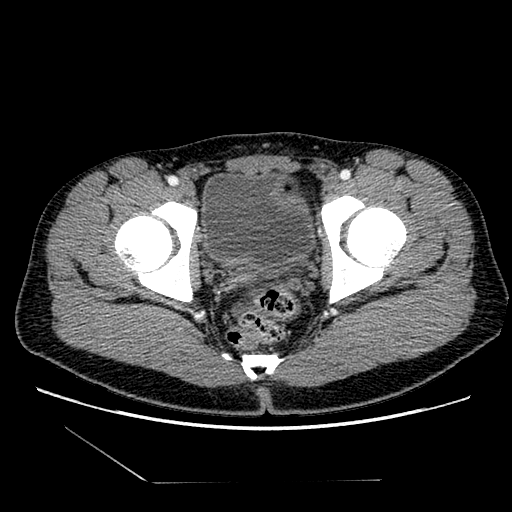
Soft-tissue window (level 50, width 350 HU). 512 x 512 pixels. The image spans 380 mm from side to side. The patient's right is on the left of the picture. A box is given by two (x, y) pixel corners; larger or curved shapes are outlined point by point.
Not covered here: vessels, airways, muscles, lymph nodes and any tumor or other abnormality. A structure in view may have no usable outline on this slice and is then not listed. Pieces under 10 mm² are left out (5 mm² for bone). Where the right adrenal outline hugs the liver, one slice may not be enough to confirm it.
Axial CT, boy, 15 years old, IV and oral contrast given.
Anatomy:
[{"structure": "right femoral head", "location": ["(115, 217)-(171, 271)"]},
{"structure": "urinary bladder", "location": ["outline (221, 172) (269, 174) (286, 186) (309, 218) (314, 234) (313, 246) (304, 259) (287, 269) (272, 269) (217, 262) (208, 256) (202, 231) (204, 188) (213, 175)"]},
{"structure": "large intestine", "location": ["outline (267, 283) (278, 284) (292, 291) (300, 304) (299, 315) (288, 325) (286, 335) (277, 343) (249, 352) (235, 351) (227, 345) (224, 338) (226, 315) (243, 294)"]},
{"structure": "left femoral head", "location": ["outline (373, 208) (384, 209) (393, 213) (405, 230) (405, 240) (398, 252) (389, 263) (379, 266) (362, 262) (351, 252) (348, 246) (348, 236) (352, 221) (362, 212)"]},
{"structure": "other bones", "location": ["outline (167, 202) (182, 204) (196, 213) (195, 227) (189, 249) (188, 267) (191, 298) (188, 301) (175, 299) (146, 287) (140, 282) (137, 275) (139, 272) (147, 272) (157, 268) (165, 260) (170, 260) (180, 249) (177, 231) (164, 219) (159, 219) (152, 213) (156, 208)", "outline (245, 355) (275, 355) (280, 361) (271, 373) (268, 373) (263, 365) (253, 365) (251, 367) (251, 370) (256, 376) (253, 379) (246, 374) (242, 366) (242, 358)", "outline (346, 195) (359, 200) (363, 204) (363, 209) (354, 212) (342, 222) (339, 230) (339, 246) (348, 257) (352, 258) (354, 256) (369, 266) (381, 266) (383, 272) (377, 281) (337, 300) (330, 290) (332, 254) (321, 213) (326, 204)"]},
{"structure": "skin surface", "location": ["outline (265, 132) (295, 132) (346, 142) (384, 144) (434, 160) (459, 176) (479, 205) (491, 249) (507, 288) (507, 303) (495, 338) (443, 375) (408, 393) (352, 411) (299, 419) (222, 419) (153, 407) (83, 381) (38, 358) (23, 346) (14, 321) (16, 303) (38, 221) (61, 187) (89, 168) (122, 154) (158, 151) (228, 134)"]}]